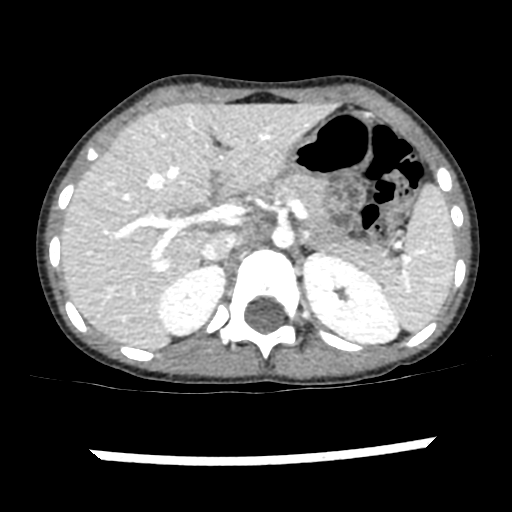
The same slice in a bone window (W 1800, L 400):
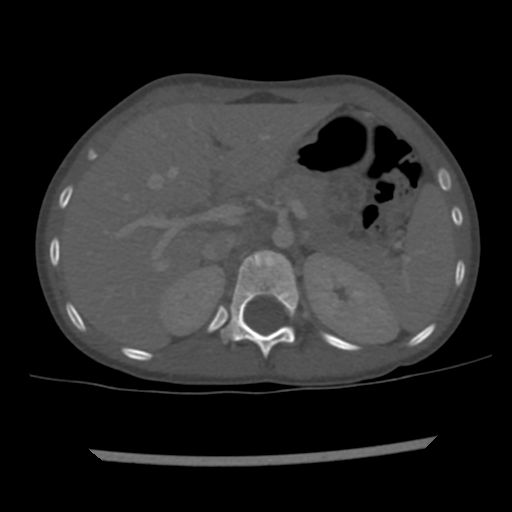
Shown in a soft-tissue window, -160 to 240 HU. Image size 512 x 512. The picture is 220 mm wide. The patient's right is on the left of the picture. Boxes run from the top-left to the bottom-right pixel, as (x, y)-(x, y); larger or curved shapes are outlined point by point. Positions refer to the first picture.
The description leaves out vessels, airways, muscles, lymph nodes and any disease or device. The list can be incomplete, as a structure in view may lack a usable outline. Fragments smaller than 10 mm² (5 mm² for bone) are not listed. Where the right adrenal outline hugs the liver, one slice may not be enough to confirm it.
Axial CT image, female, 3 years old, IV contrast given.
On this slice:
Spinal canal: (245, 298)-(283, 333)
Liver: outline (334, 102) (340, 104) (289, 148) (283, 167) (269, 181) (235, 195) (223, 196) (218, 191) (218, 173) (211, 171) (210, 192) (203, 200) (178, 209) (149, 211) (119, 229) (118, 238) (138, 228) (157, 230) (158, 236) (149, 253) (154, 259) (179, 236) (191, 232) (209, 234) (200, 247) (197, 265) (171, 282) (160, 296) (158, 316) (169, 337) (165, 345) (155, 348) (128, 345) (99, 330) (85, 318) (68, 288) (61, 251) (62, 229) (79, 181) (124, 129) (150, 112) (176, 105) (309, 105)
Spleen: outline (427, 183) (440, 192) (449, 218) (453, 245) (452, 278) (447, 295) (435, 314) (418, 330) (408, 331) (396, 317) (384, 288) (391, 278) (406, 272) (411, 259) (405, 249) (408, 228) (418, 196)
Stomach: outline (341, 111) (349, 111) (360, 116) (369, 127) (369, 153) (365, 161) (357, 168) (330, 175) (319, 175) (294, 166) (290, 159) (295, 148) (324, 121)
Pancreas: outline (297, 174) (313, 176) (321, 181) (320, 206) (329, 232) (386, 252) (400, 261) (401, 271) (383, 282) (342, 257) (310, 246) (310, 230) (305, 207) (296, 198) (280, 199) (274, 189) (275, 180)
Small intestine: (322, 175)-(365, 234)
Large intestine: outline (374, 122) (389, 125) (404, 138) (413, 147) (425, 169) (425, 177) (408, 216) (382, 245) (374, 245) (356, 224) (360, 209) (372, 193) (371, 186) (360, 179) (358, 173) (371, 153) (371, 126)
Right kidney: outline (206, 266) (218, 266) (223, 271) (225, 284) (221, 297) (206, 320) (195, 330) (180, 335) (168, 332) (160, 315) (160, 303) (164, 292) (179, 278)
Left kidney: outline (316, 253) (336, 256) (377, 282) (398, 323) (399, 329) (393, 339) (380, 343) (352, 341) (318, 318) (308, 300) (303, 279) (304, 261)
Bones: (49, 237)-(60, 266); (58, 185)-(73, 209); (65, 302)-(86, 331); (121, 346)-(153, 360); outline (254, 252) (282, 254) (296, 270) (295, 281) (299, 292) (292, 317) (272, 295) (257, 295) (247, 303) (244, 321) (257, 332) (266, 335) (282, 326) (293, 328) (293, 343) (276, 343) (266, 357) (259, 346) (248, 339) (229, 339) (223, 342) (220, 330) (229, 323) (229, 317) (219, 328) (207, 331) (218, 306) (222, 305) (229, 310) (238, 269) (243, 259); (320, 331)-(361, 351); (407, 323)-(435, 346); (437, 168)-(451, 191); (450, 206)-(463, 226); (454, 260)-(465, 286)
Skin surface: outline (182, 74) (258, 81) (332, 75) (361, 78) (399, 98) (433, 130) (465, 178) (475, 207) (479, 238) (477, 274) (469, 302) (456, 327) (438, 348) (415, 363) (342, 387) (305, 388) (273, 383) (192, 386) (151, 381) (114, 369) (86, 354) (68, 338) (48, 305) (37, 266) (37, 227) (48, 187) (70, 150) (107, 112) (147, 84)